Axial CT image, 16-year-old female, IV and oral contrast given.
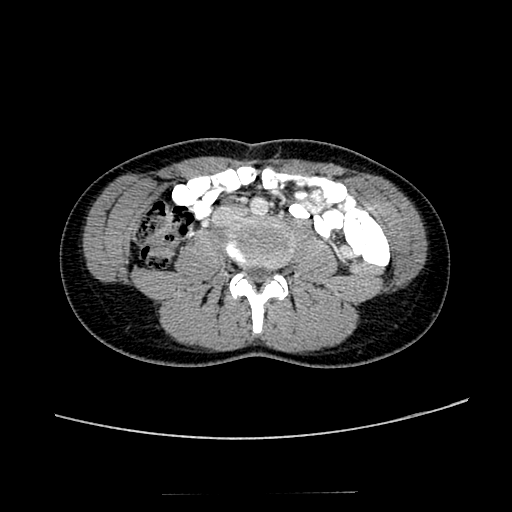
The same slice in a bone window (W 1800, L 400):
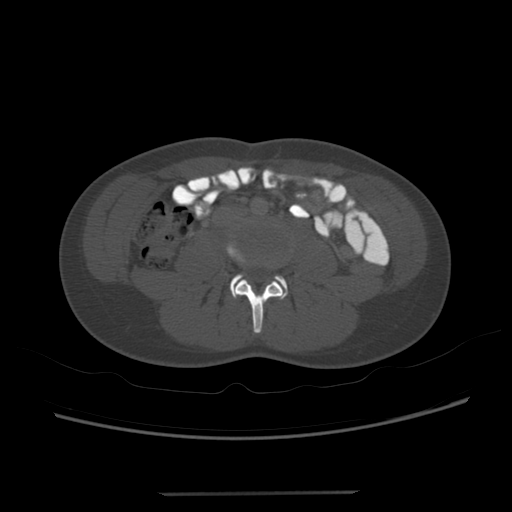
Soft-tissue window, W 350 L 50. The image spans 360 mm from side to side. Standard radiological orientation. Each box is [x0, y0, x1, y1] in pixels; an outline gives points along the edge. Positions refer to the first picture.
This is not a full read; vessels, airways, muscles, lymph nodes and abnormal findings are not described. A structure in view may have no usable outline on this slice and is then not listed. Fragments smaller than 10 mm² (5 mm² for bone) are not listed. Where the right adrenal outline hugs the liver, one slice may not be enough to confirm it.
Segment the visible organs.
Small intestine: outline 239,166 307,174 341,183 383,232 389,246 387,263 380,265 362,258 345,258 339,249 345,240 340,232 334,231 326,239 313,229 311,219 287,213 279,198 269,197 254,183 222,194 204,218 198,217 190,204 172,197 173,186 178,180
Large intestine: outline 158,197 190,207 200,226 179,251 175,264 170,270 145,267 140,260 141,249 132,239 132,233 138,220; [349, 260, 384, 275]
Skeleton: [227, 246, 239, 256]; outline 238,274 241,274 242,277 247,280 256,294 260,294 265,286 276,275 281,276 287,284 287,294 282,299 271,297 263,304 264,310 262,326 261,331 258,333 255,333 253,330 251,313 252,310 248,299 244,295 234,297 231,294 229,288 230,282 232,278
Outer skin contour: outline 197,138 227,138 243,142 301,138 328,142 362,154 410,182 434,208 449,247 447,292 431,326 404,349 351,367 309,367 268,357 246,357 200,367 176,367 129,357 98,340 77,318 62,284 60,243 66,220 83,192 110,169 144,152